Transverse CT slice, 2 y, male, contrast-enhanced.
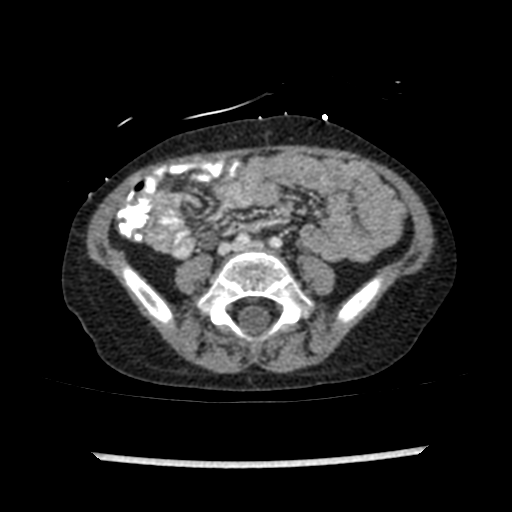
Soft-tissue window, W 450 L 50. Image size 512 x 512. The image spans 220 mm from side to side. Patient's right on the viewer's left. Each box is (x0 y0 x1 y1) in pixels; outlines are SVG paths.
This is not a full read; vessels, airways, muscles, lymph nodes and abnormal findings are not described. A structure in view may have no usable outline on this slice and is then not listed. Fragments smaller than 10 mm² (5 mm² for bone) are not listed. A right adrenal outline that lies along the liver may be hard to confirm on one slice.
Structures:
| Structure | Location |
|---|---|
| Large intestine | outline M144 174L153 175L157 181V187L153 197L151 215L144 229V238L141 241L134 242L117 234L114 228V219L122 198L133 182Z; (266 217 291 226) |
| Small intestine | outline M161 188L166 189L170 193L187 192L202 203V206L196 207L184 197L181 199L179 210L184 217V224L190 228L191 235L197 242L195 251L186 259L178 260L168 253L156 250L146 241L145 231L154 209V199Z; outline M280 154H300L318 160L335 158L345 163L357 160L369 166L396 192L407 209L408 217L400 238L365 264L348 258L330 262L318 255L300 236L305 224L316 223L328 215L326 199L315 190L287 187L281 198L267 207L229 208L217 221L204 223V218L213 214L221 203L211 192L208 181L190 178L194 168L176 175L165 173L160 179L151 172L182 158L221 159Z; (221 218 265 236) |
| Skeleton | outline M126 268L131 270L143 281L166 305L171 314V317L166 322L161 321L151 314L127 284L123 273Z; outline M246 252L271 255L283 265L299 291L311 303L307 317H300L291 324H283L270 333L282 314L283 306L270 297L245 295L231 301L224 308L242 336L228 325H218L211 320L210 313L198 304L199 301L213 286L225 265L232 258Z; outline M375 279L379 280V286L372 298L351 319L347 321L342 320L339 317V313L344 305Z |
| Outer skin contour | outline M284 114L318 117L350 130L395 158L429 189L446 216L456 252L453 282L442 304L403 356L385 369L354 381L282 392L232 393L155 385L117 371L99 355L68 306L63 292L64 253L78 210L109 177L171 136L223 120Z |